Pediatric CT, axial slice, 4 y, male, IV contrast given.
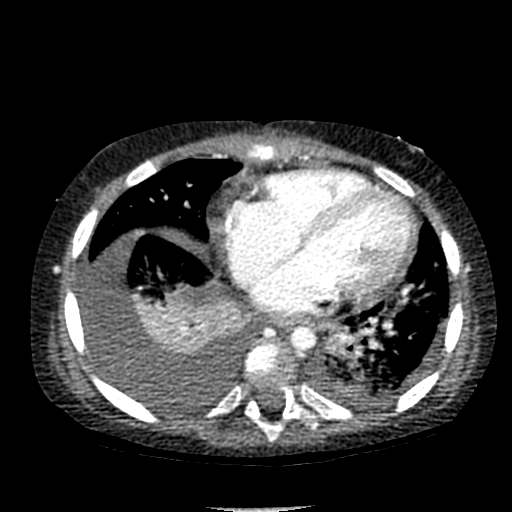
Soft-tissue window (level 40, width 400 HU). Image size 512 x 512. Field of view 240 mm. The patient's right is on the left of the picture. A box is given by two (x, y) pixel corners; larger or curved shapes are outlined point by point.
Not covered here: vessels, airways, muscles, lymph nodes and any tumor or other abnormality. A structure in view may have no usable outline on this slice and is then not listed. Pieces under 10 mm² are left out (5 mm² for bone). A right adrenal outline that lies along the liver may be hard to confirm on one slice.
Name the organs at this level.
Right lung, heart, spinal canal, esophagus and left lung.
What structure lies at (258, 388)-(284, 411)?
Spinal canal.
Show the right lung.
Outline (188, 158) (231, 159) (241, 166) (221, 183) (207, 204) (205, 224) (208, 235) (205, 239) (173, 226) (155, 229) (160, 237) (191, 254) (203, 265) (206, 270) (203, 279) (194, 284) (183, 279) (169, 279) (158, 273) (154, 278) (130, 282) (130, 258) (136, 243) (147, 231) (143, 227) (134, 227) (120, 234) (93, 258) (90, 257) (92, 237) (111, 205) (128, 189) (166, 166).
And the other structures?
- Heart: outline (309, 163) (343, 166) (368, 174) (401, 194) (413, 208) (417, 219) (415, 249) (393, 281) (370, 297) (331, 310) (294, 310) (251, 299) (230, 279) (219, 247) (222, 212) (244, 184) (272, 170)
- Esophagus: (272, 313)-(299, 328)
- Left lung: outline (425, 221) (435, 230) (445, 257) (451, 282) (449, 311) (419, 367) (397, 388) (377, 389) (369, 381) (363, 362) (368, 352) (378, 347) (380, 335) (392, 327) (389, 306) (407, 292) (404, 276) (415, 252) (418, 231)
- Skeleton: (65, 294)-(83, 351); outline (92, 211) (96, 212) (95, 222) (85, 244) (79, 253) (74, 256) (72, 254) (74, 235) (80, 223); outline (96, 380) (99, 380) (107, 384) (140, 404) (154, 418) (154, 420) (145, 421) (129, 414) (113, 404) (100, 391) (96, 385); (127, 162)-(155, 185); (212, 386)-(241, 415); (246, 346)-(272, 371); outline (303, 386) (344, 408) (349, 413) (348, 416) (343, 418) (317, 417) (316, 421) (318, 424) (314, 430) (306, 424) (303, 416) (290, 417) (284, 424) (284, 428) (278, 437) (271, 440) (257, 421) (246, 413) (249, 403) (254, 402) (259, 412) (257, 419) (260, 422) (265, 424) (279, 422) (283, 417) (286, 406) (285, 387) (291, 390) (293, 402) (297, 406) (307, 412) (317, 414) (318, 412) (304, 400) (302, 395); (256, 146)-(272, 158); (376, 168)-(413, 195); outline (433, 374) (435, 374) (437, 378) (425, 394) (415, 403) (406, 409) (400, 411) (398, 409) (400, 398) (416, 384); (442, 232)-(459, 273); (446, 305)-(462, 350)
- Outer skin contour: outline (291, 119) (352, 124) (405, 140) (429, 156) (463, 198) (487, 253) (497, 317) (491, 353) (464, 403) (444, 423) (406, 437) (342, 451) (268, 458) (228, 458) (163, 451) (99, 433) (74, 420) (54, 404) (40, 386) (30, 344) (30, 292) (34, 262) (44, 229) (64, 190) (103, 148) (144, 130) (199, 120)